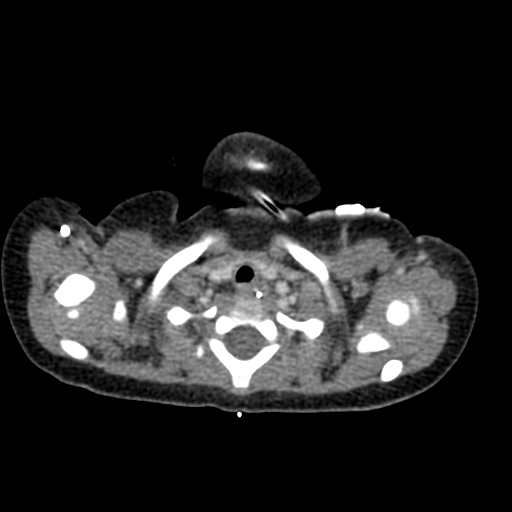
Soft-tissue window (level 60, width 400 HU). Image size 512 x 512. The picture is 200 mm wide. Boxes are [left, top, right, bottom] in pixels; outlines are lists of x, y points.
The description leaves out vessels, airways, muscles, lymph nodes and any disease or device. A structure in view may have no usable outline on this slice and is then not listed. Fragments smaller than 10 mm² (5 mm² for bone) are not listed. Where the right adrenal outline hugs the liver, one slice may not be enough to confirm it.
Pediatric CT, axial slice, male, younger than 2 years, IV and bladder contrast given.
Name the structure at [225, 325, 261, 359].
Spinal canal.
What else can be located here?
Esophagus: [234, 281, 269, 300]
Skeleton: [54, 274, 94, 306]; [60, 340, 87, 358]; [68, 309, 78, 318]; [114, 301, 125, 320]; outline 208,237 212,238 213,240 193,261 188,263 176,272 167,281 159,291 159,293 153,299 152,287 154,285 154,280 163,264 178,252 194,244 197,244; [167, 306, 191, 325]; [203, 306, 216, 317]; outline 213,338 219,340 224,345 226,350 238,360 249,360 263,348 274,343 277,344 279,347 266,362 252,373 246,387 236,387 234,385 232,375 229,370 219,360 210,347 209,341; outline 234,311 241,313 247,318 254,318 260,321 263,321 265,319 271,320 276,327 277,332 273,341 270,341 266,338 255,326 250,323 238,324 228,331 219,334 215,329 217,320 221,316 232,316 232,313; [276, 312, 323, 339]; outline 288,242 307,250 323,262 328,274 325,284 313,272 301,264 291,254 286,247 286,244; [357, 333, 389, 352]; [381, 359, 402, 381]; [386, 300, 409, 325]
Outer skin contour: outline 240,132 263,134 297,153 315,174 321,194 327,201 363,204 381,210 419,233 445,240 467,257 477,279 474,323 460,355 435,384 405,400 367,410 232,412 131,401 98,394 48,374 25,353 1,307 1,300 4,301 0,272 1,233 14,217 26,205 46,197 63,198 93,215 104,213 134,195 155,190 194,205 204,195 203,172 210,152 224,138